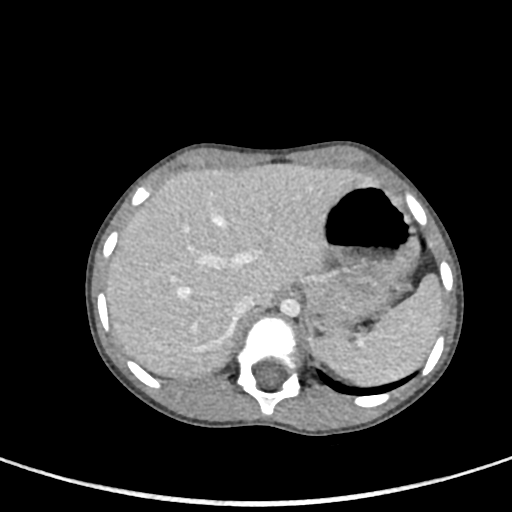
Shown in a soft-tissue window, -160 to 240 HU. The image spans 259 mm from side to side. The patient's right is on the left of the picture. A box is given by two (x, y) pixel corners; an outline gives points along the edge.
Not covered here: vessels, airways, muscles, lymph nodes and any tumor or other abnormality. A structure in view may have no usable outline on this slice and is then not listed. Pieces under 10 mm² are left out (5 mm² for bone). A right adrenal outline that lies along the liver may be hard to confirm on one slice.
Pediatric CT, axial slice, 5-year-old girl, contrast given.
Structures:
Spinal canal at (254, 360)-(286, 388). Left lung: (330, 382)-(355, 392); (363, 386)-(389, 392). Liver at outline (270, 164) (340, 168) (366, 174) (374, 181) (352, 185) (327, 204) (319, 223) (321, 243) (327, 255) (323, 268) (280, 289) (268, 305) (250, 307) (235, 326) (227, 355) (212, 372) (198, 378) (176, 379) (143, 367) (118, 340) (106, 297) (108, 268) (126, 224) (154, 192) (180, 172). The spleen is at outline (430, 272) (437, 276) (440, 284) (441, 319) (431, 349) (415, 370) (392, 381) (361, 386) (344, 379) (326, 365) (317, 348) (318, 334) (353, 335) (371, 329) (416, 292) (424, 276). Stomach at outline (362, 184) (379, 185) (397, 200) (413, 224) (421, 245) (418, 262) (393, 287) (390, 302) (378, 311) (365, 314) (348, 309) (334, 296) (330, 273) (339, 259) (325, 245) (322, 236) (322, 219) (329, 205) (346, 190). The pancreas is at outline (320, 279) (327, 280) (330, 293) (340, 306) (365, 318) (365, 320) (359, 326) (352, 330) (341, 329) (329, 326) (321, 322) (316, 317) (310, 304) (309, 288) (314, 280). Large intestine: (418, 231)-(428, 252). The left adrenal gland is at (304, 310)-(317, 361). Skeleton at (98, 295)-(107, 326); (104, 233)-(117, 255); (129, 362)-(157, 387); (132, 188)-(147, 204); outline (265, 318) (275, 318) (287, 325) (291, 330) (294, 344) (288, 355) (290, 364) (279, 357) (268, 355) (257, 360) (251, 366) (250, 369) (256, 388) (262, 392) (272, 394) (279, 392) (291, 376) (295, 376) (298, 383) (297, 393) (281, 399) (270, 413) (265, 413) (259, 402) (238, 381) (241, 371) (239, 356) (246, 345) (252, 328); (356, 394)-(386, 407); (407, 196)-(425, 223); (424, 339)-(443, 372); (440, 263)-(451, 288). Outer skin contour at outline (328, 141) (362, 144) (388, 159) (424, 196) (451, 240) (461, 272) (463, 315) (455, 351) (443, 373) (429, 389) (395, 415) (371, 427) (339, 435) (306, 435) (258, 425) (193, 425) (174, 419) (139, 399) (115, 377) (102, 359) (92, 337) (86, 308) (88, 256) (94, 238) (114, 204) (146, 170) (186, 146) (215, 143) (282, 148).